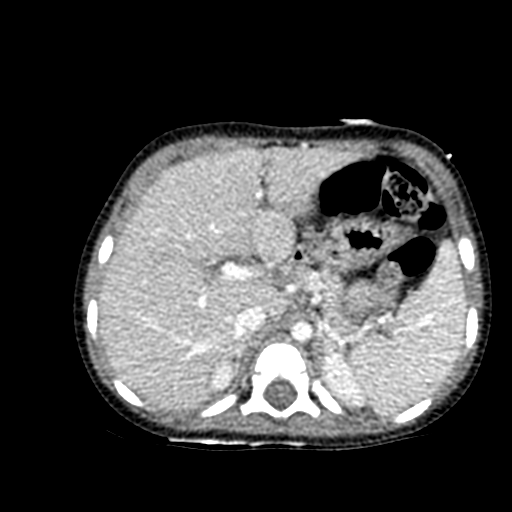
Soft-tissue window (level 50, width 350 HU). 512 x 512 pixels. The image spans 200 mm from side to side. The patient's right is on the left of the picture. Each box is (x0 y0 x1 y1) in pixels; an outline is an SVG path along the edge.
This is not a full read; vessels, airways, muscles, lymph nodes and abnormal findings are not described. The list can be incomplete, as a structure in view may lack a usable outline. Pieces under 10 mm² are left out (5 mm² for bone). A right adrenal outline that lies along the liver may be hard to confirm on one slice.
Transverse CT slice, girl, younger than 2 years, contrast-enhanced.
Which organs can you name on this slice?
Liver, right kidney, right adrenal gland, spinal canal, duodenum, stomach, large intestine, left kidney, pancreas and spleen.
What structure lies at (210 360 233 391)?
Right kidney.
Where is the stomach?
Outline M353 217H370L401 224L411 230V235L378 259L358 267L332 268L315 262L307 252V245L313 240L325 237L339 224Z; (342 278 399 319).
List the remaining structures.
- Liver: outline M272 147L331 149L356 152L361 157L327 174L318 184L309 210L292 220L296 228V243L271 273L287 299L284 311L236 341L227 354L211 366L207 375V395L199 405L186 410H171L157 405L121 379L103 342L101 293L116 248L146 190L168 168L202 156Z
- Right adrenal gland: outline M241 343H245L246 346L242 351L238 373L235 376L237 355H228Z
- Spinal canal: (267 381 294 407)
- Duodenum: (286 245 309 265)
- Large intestine: outline M375 154L402 160L425 177L446 211L448 220L443 229L425 232L409 222L378 213L333 219L319 214L317 193L324 179Z; (376 235 437 284)
- Left kidney: (321 352 365 407)
- Pancreas: outline M329 277L336 278L341 284V295L339 299V305L344 315L354 326V328L349 332L340 333L336 331L330 324L326 285V281Z
- Spleen: outline M445 239L450 240L455 248L465 294L464 330L457 358L445 379L428 395L403 410L380 414L368 399L352 366V348L396 318L405 299L429 275L440 243Z
- Bones: (87 300 97 336); (98 236 112 263); (114 380 142 405); (202 395 235 416); outline M275 343L289 344L299 352L304 361V371L308 377L307 394L319 410L317 416L314 417L302 410H297L286 417H276L264 411H251L246 414L242 412L241 406L252 396L254 387L252 377L261 373L255 370L257 359L266 347Z with a hole M277 375L288 379L298 392L296 400L281 412L274 409L262 397L266 385Z; (312 380 341 413); (395 399 430 422); (458 238 474 269); (466 308 477 347)
- Skin surface: outline M224 120L273 125L378 122L400 126L434 141L460 172L488 253L492 281L491 327L483 359L467 391L449 411L417 436L341 451H233L210 439L187 448L175 447L124 419L94 387L82 363L72 321L74 281L88 232L120 174L145 144L173 128Z